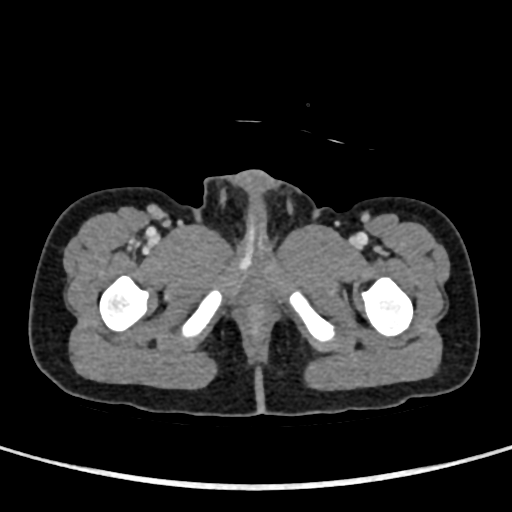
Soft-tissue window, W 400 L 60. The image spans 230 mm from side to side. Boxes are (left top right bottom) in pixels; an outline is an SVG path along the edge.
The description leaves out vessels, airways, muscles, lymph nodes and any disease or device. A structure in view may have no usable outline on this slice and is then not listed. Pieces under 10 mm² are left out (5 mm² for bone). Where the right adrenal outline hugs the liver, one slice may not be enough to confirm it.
Pediatric CT, axial slice, 2-year-old male, with contrast.
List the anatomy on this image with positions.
- Rectum: (247 301 264 321)
- Upper right femur: (100 276 147 330)
- Upper left femur: (362 278 411 335)
- Remaining bones: outline M214 290L219 292L221 299L219 305L209 321L197 334L191 336L184 335L182 330L184 324L197 310L203 300Z; outline M295 292H299L309 306L321 318L333 327V335L330 339L321 341L311 334L301 316L290 302V297Z
- Body surface (skin): outline M248 170L283 180L317 202L333 208L377 197H405L424 202L446 216L467 251L477 294L479 350L468 378L447 393L385 409L253 418L147 412L82 399L53 383L33 357L28 316L38 260L60 215L88 194L118 187L151 188L189 202L197 198L212 179Z